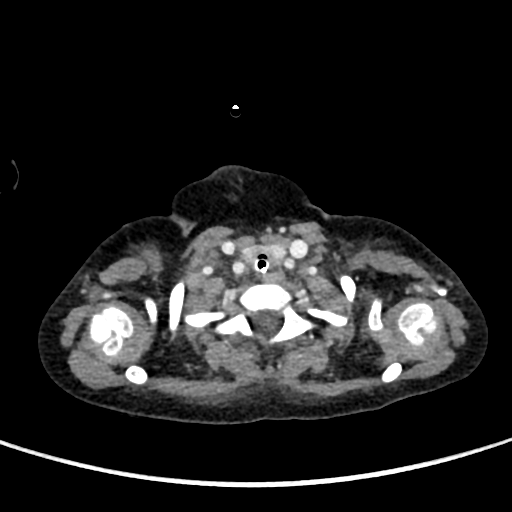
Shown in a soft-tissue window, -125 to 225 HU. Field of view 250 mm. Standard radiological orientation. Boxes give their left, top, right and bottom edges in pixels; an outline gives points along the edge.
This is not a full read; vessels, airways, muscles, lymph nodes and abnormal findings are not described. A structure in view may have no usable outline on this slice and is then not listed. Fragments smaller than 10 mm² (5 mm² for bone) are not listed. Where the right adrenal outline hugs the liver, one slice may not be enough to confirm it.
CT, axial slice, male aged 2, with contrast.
Anatomy:
| Label | Position |
|---|---|
| Vertebral canal | left=252, top=311, right=281, bottom=336 |
| Esophagus | left=263, top=272, right=283, bottom=282 |
| Bone | left=91, top=307, right=132, bottom=355; left=126, top=366, right=146, bottom=383; left=146, top=300, right=156, bottom=321; left=169, top=283, right=183, bottom=329; left=186, top=312, right=223, bottom=326; outline (240, 314) (243, 315) (249, 326) (251, 332) (250, 335) (246, 335) (239, 330) (236, 330) (233, 333) (222, 333) (217, 329) (221, 324); left=240, top=284, right=289, bottom=310; outline (287, 307) (289, 307) (303, 320) (307, 321) (310, 324) (310, 327) (293, 337) (273, 341) (272, 340) (278, 334) (284, 324) (285, 315) (283, 311); left=308, top=309, right=346, bottom=326; left=340, top=276, right=355, bottom=300; left=368, top=301, right=381, bottom=329; left=382, top=363, right=401, bottom=381; left=399, top=304, right=435, bottom=344 |
| Body surface (skin) | outline (224, 166) (245, 166) (284, 176) (326, 210) (379, 218) (420, 240) (459, 277) (483, 315) (487, 342) (477, 366) (466, 377) (450, 385) (366, 413) (313, 421) (269, 420) (229, 427) (198, 427) (139, 419) (87, 405) (69, 395) (48, 374) (38, 350) (40, 325) (54, 299) (92, 251) (113, 232) (145, 216) (167, 214) (172, 200) (183, 187) |